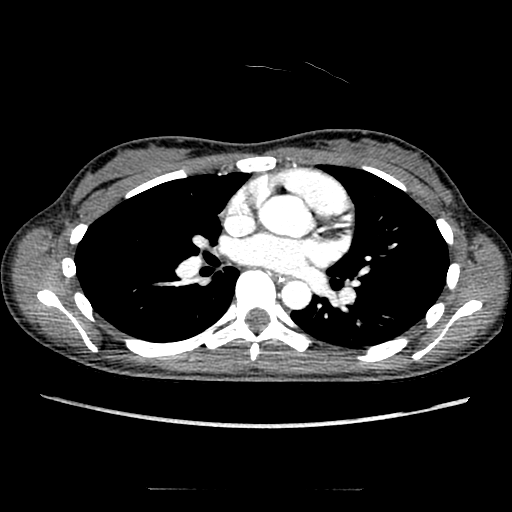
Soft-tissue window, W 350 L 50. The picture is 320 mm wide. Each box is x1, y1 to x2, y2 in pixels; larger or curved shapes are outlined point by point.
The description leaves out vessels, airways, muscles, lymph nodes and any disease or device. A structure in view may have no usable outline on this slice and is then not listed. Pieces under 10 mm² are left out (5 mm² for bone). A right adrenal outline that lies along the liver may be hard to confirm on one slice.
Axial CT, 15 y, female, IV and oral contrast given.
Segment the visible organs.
| Label | Position |
|---|---|
| Spinal canal | x1=245 y1=308 x2=270 y2=331 |
| Right lung | outline [233, 170, 244, 172, 249, 177, 223, 210, 222, 230, 212, 248, 215, 255, 239, 271, 233, 299, 223, 315, 204, 331, 170, 342, 137, 339, 107, 325, 95, 313, 76, 281, 74, 249, 89, 224, 120, 200, 164, 182, 199, 172] with a hole [195, 256, 200, 258, 201, 265, 193, 276, 187, 278, 181, 274, 180, 266] |
| Left lung | outline [328, 166, 361, 170, 394, 186, 433, 220, 445, 243, 447, 270, 441, 290, 426, 311, 401, 331, 362, 339, 350, 336, 343, 340, 337, 337, 330, 339, 308, 332, 292, 317, 293, 312, 313, 305, 317, 312, 325, 303, 349, 314, 358, 297, 357, 289, 362, 285, 360, 279, 372, 269, 370, 262, 373, 257, 367, 254, 363, 257, 364, 264, 354, 275, 343, 279, 329, 273, 329, 269, 350, 252, 356, 232, 356, 205, 343, 184, 326, 170] with a hole [394, 241, 398, 245, 387, 250, 387, 245] |
| Heart | outline [289, 166, 322, 170, 334, 177, 347, 192, 353, 204, 354, 217, 346, 252, 323, 268, 301, 272, 278, 272, 229, 260, 222, 252, 219, 240, 222, 217, 231, 197, 253, 177] |
| Esophagus | x1=272 y1=274 x2=290 y2=286 |
| Right breast | outline [157, 137, 193, 138, 210, 145, 213, 150, 126, 175, 99, 188, 75, 210, 71, 210, 78, 177, 90, 161, 122, 144] |
| Left breast | outline [339, 130, 381, 132, 404, 140, 423, 151, 445, 172, 454, 185, 459, 199, 459, 217, 455, 217, 421, 181, 396, 165, 364, 155, 307, 145, 322, 134] |
| Bones | outline [42, 290, 49, 290, 57, 297, 62, 306, 77, 321, 89, 340, 96, 348, 94, 351, 87, 346, 74, 323, 62, 310, 52, 305, 46, 305, 40, 301, 38, 298, 38, 293]; x1=62 y1=258 x2=75 y2=276; x1=70 y1=224 x2=86 y2=243; outline [77, 293, 82, 294, 88, 301, 91, 307, 91, 319, 86, 317, 77, 306, 74, 298]; outline [249, 270, 259, 270, 269, 275, 275, 301, 292, 322, 288, 327, 307, 340, 307, 346, 302, 351, 279, 339, 269, 338, 257, 343, 259, 352, 252, 358, 252, 343, 240, 337, 214, 348, 202, 343, 187, 351, 156, 357, 142, 356, 128, 347, 128, 340, 156, 344, 179, 342, 193, 338, 210, 328, 217, 332, 229, 325, 232, 319, 217, 323, 237, 302, 236, 284, 240, 276] with a hole [254, 307, 264, 309, 270, 316, 268, 325, 258, 336, 248, 329, 244, 321, 246, 313]; outline [179, 170, 181, 170, 184, 173, 182, 177, 177, 177, 163, 181, 134, 195, 127, 195, 131, 190, 149, 180]; x1=237 y1=156 x2=275 y2=171; outline [397, 339, 405, 340, 405, 344, 400, 350, 389, 357, 377, 361, 363, 361, 360, 359, 360, 357, 365, 355, 373, 346]; outline [367, 167, 375, 168, 392, 176, 398, 180, 404, 187, 402, 189, 394, 185, 382, 177, 369, 171, 366, 168]; outline [471, 300, 477, 300, 480, 302, 481, 306, 470, 314, 455, 319, 449, 325, 447, 330, 440, 339, 428, 351, 419, 358, 414, 358, 414, 354, 426, 348, 432, 343, 440, 335, 454, 314, 464, 304]; x1=426 y1=304 x2=443 y2=326; x1=437 y1=219 x2=453 y2=242; x1=447 y1=264 x2=459 y2=287 |
| Skin surface | outline [327, 128, 373, 130, 419, 148, 446, 172, 469, 207, 510, 245, 510, 298, 498, 331, 473, 356, 431, 375, 390, 383, 239, 385, 147, 381, 107, 375, 63, 359, 34, 340, 10, 313, 1, 296, 1, 252, 31, 218, 52, 203, 72, 179, 102, 152, 124, 142, 154, 136, 260, 142] |